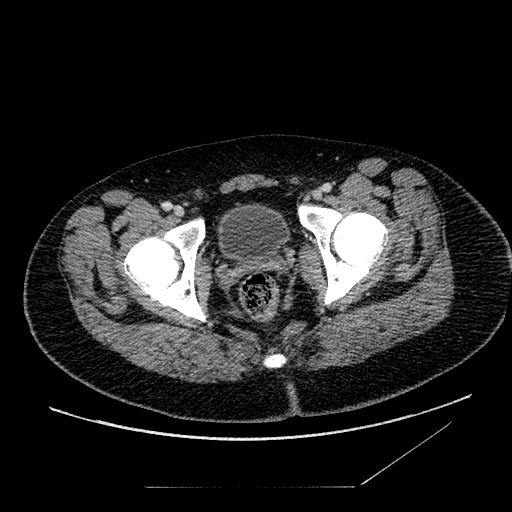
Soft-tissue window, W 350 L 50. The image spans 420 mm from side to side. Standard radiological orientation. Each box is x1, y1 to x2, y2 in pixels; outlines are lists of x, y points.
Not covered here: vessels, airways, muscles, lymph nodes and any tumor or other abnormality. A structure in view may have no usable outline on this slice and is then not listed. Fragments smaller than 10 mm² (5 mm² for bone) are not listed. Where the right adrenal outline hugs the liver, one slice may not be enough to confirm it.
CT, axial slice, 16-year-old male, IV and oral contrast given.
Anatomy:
Right proximal femur: x1=125 y1=239 x2=177 y2=292
Urinary bladder: outline [251, 203, 261, 204, 277, 211, 289, 232, 283, 250, 277, 256, 258, 263, 239, 261, 219, 250, 219, 227, 224, 215]
Rectum: x1=238 y1=271 x2=278 y2=321
Left femoral head: x1=334 y1=213 x2=387 y2=266
Other bones: outline [195, 220, 201, 220, 204, 227, 203, 239, 195, 253, 193, 270, 193, 288, 197, 302, 204, 315, 203, 320, 185, 315, 150, 296, 153, 292, 167, 287, 183, 268, 183, 260, 179, 248, 170, 241, 166, 243, 161, 239, 173, 228]; x1=266 y1=355 x2=283 y2=366; outline [302, 206, 328, 208, 338, 212, 343, 218, 330, 235, 329, 250, 331, 254, 337, 262, 343, 259, 352, 265, 359, 267, 367, 266, 369, 268, 366, 274, 344, 295, 328, 303, 324, 300, 328, 286, 326, 268, 315, 235, 300, 221, 299, 209]
Skin surface: outline [257, 134, 296, 134, 384, 146, 422, 158, 455, 179, 489, 212, 510, 240, 509, 295, 501, 323, 489, 341, 450, 371, 385, 403, 348, 413, 291, 417, 250, 425, 186, 421, 125, 405, 94, 391, 55, 365, 30, 332, 24, 314, 23, 292, 30, 252, 56, 212, 88, 186, 141, 160, 181, 148]